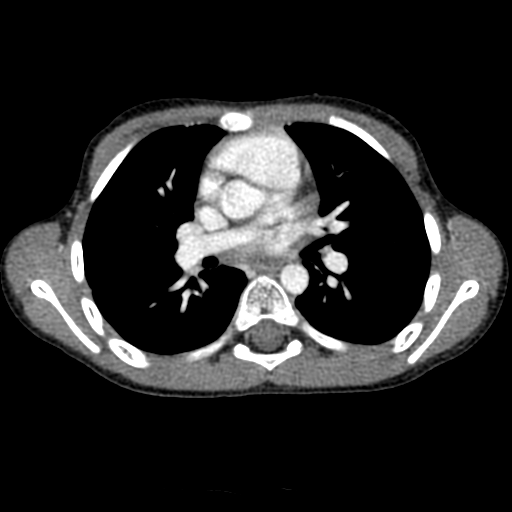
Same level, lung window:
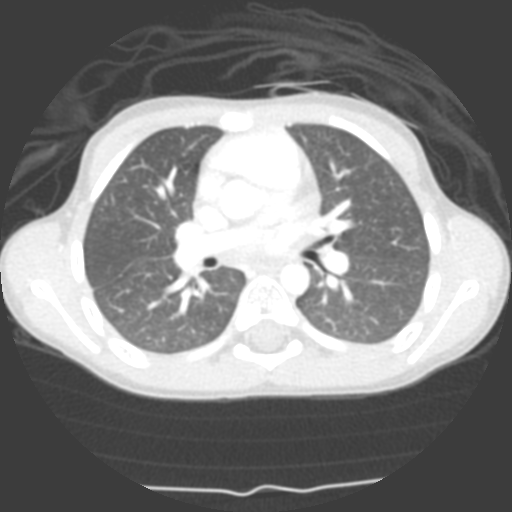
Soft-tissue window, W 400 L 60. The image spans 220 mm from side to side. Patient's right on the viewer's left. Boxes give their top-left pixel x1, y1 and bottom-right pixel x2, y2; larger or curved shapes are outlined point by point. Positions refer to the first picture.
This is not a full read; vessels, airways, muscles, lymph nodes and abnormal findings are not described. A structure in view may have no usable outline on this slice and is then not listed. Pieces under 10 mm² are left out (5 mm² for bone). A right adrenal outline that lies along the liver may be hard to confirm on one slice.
CT, axial slice, boy aged 5, with intravenous and oral contrast.
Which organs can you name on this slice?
Right lung, spinal canal, esophagus and left lung.
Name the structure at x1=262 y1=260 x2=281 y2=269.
Esophagus.
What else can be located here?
- Right lung: outline [194, 126, 215, 127, 221, 135, 201, 160, 191, 215, 175, 228, 175, 248, 171, 256, 179, 273, 169, 290, 178, 290, 185, 304, 191, 296, 199, 296, 206, 288, 202, 273, 207, 270, 232, 268, 240, 271, 245, 279, 231, 317, 215, 338, 180, 351, 152, 351, 125, 338, 99, 308, 86, 275, 84, 236, 96, 201, 127, 156, 155, 132]
- Spinal canal: x1=253 y1=322 x2=284 y2=351
- Left lung: outline [296, 124, 329, 126, 361, 140, 396, 171, 419, 210, 429, 252, 425, 283, 412, 316, 386, 339, 362, 342, 327, 333, 315, 326, 296, 304, 311, 285, 339, 290, 347, 301, 352, 297, 346, 282, 349, 258, 334, 247, 336, 237, 352, 225, 342, 216, 349, 202, 345, 200, 328, 211, 322, 210, 322, 196, 312, 164, 290, 133, 290, 128]
- Bones: outline [37, 279, 43, 280, 51, 288, 65, 312, 82, 333, 99, 348, 97, 352, 92, 351, 72, 331, 62, 315, 51, 302, 44, 298, 38, 297, 32, 291, 31, 283]; x1=70 y1=241 x2=83 y2=281; x1=81 y1=298 x2=103 y2=334; outline [128, 146, 130, 147, 119, 164, 99, 193, 92, 199, 92, 190, 103, 171, 109, 163]; outline [113, 338, 122, 340, 140, 351, 144, 356, 147, 365, 144, 367, 136, 367, 122, 360, 114, 353, 109, 346, 109, 341]; outline [221, 338, 223, 338, 223, 342, 214, 350, 206, 354, 200, 355, 197, 358, 191, 355, 194, 352, 216, 344]; x1=220 y1=113 x2=249 y2=131; outline [294, 340, 297, 340, 301, 344, 300, 351, 297, 354, 286, 358, 271, 369, 268, 369, 254, 361, 239, 358, 234, 354, 234, 348, 238, 344, 244, 345, 254, 354, 279, 354, 284, 352, 290, 342]; x1=236 y1=278 x2=297 y2=329; x1=304 y1=325 x2=343 y2=349; outline [332, 116, 349, 122, 369, 134, 384, 149, 387, 154, 387, 157, 380, 153, 355, 133, 331, 123, 330, 118]; x1=394 y1=323 x2=421 y2=351; outline [467, 280, 475, 280, 477, 282, 478, 290, 476, 294, 457, 305, 431, 343, 415, 361, 410, 363, 408, 361, 408, 358, 427, 339, 454, 299, 460, 286]; x1=424 y1=213 x2=440 y2=252; x1=424 y1=274 x2=440 y2=311
- Skin surface: outline [302, 94, 328, 94, 358, 100, 397, 119, 415, 139, 441, 191, 488, 227, 510, 255, 510, 291, 485, 333, 460, 355, 412, 381, 378, 391, 221, 398, 156, 396, 117, 385, 37, 337, 18, 320, 1, 297, 1, 246, 66, 201, 74, 188, 89, 144, 122, 112, 144, 102, 165, 98, 260, 100]